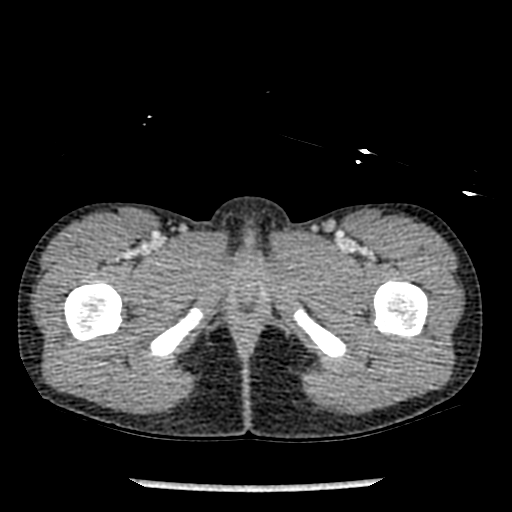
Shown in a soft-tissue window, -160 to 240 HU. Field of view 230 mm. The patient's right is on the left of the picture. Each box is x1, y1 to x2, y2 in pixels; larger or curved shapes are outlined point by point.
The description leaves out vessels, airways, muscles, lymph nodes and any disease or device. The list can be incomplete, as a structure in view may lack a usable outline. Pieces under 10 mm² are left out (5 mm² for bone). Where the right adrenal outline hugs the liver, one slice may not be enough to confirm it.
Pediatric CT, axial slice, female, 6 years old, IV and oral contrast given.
Structures:
[{"structure": "right proximal femur", "location": ["x1=67 y1=285 x2=119 y2=337"]},
{"structure": "left proximal femur", "location": ["x1=375 y1=283 x2=425 y2=333"]},
{"structure": "other bones", "location": ["outline [193, 308, 197, 308, 202, 314, 196, 325, 187, 332, 175, 348, 166, 356, 153, 355, 151, 343, 166, 330, 176, 325, 189, 314]", "outline [299, 309, 302, 310, 311, 320, 338, 338, 345, 345, 345, 350, 341, 355, 334, 357, 331, 356, 323, 352, 317, 346, 317, 344, 311, 338, 310, 335, 298, 324, 294, 317, 295, 313]", "x1=377 y1=325 x2=383 y2=331"]},
{"structure": "skin surface", "location": ["outline [241, 197, 268, 200, 301, 219, 347, 206, 386, 202, 419, 206, 440, 218, 467, 252, 481, 295, 481, 348, 466, 383, 440, 405, 398, 427, 363, 437, 311, 443, 253, 438, 227, 441, 156, 439, 78, 418, 51, 403, 26, 367, 17, 331, 20, 281, 26, 263, 43, 234, 64, 215, 94, 203, 146, 204, 186, 216, 202, 217]"]}]